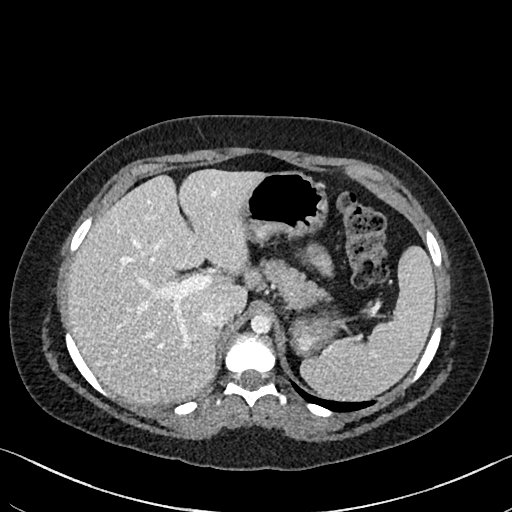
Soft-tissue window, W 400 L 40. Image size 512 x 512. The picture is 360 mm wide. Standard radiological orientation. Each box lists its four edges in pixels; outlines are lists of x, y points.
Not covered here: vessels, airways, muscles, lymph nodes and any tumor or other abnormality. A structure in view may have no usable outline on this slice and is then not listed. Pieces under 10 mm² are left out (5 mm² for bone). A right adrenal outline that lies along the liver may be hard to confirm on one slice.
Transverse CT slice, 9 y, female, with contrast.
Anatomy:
Liver: outline (208, 169) (263, 173) (248, 191) (241, 207) (247, 264) (241, 274) (233, 275) (206, 257) (198, 267) (183, 269) (181, 276) (185, 280) (195, 275) (229, 278) (245, 290) (245, 303) (237, 313) (217, 306) (203, 314) (203, 321) (216, 331) (217, 349) (213, 376) (202, 390) (172, 401) (137, 402) (100, 380) (76, 343) (68, 307) (74, 260) (92, 228) (126, 195) (163, 175) (173, 180) (177, 191) (189, 175) with a hole (178, 200) (192, 224) (193, 232) (187, 227) (179, 213). Spinal canal at left=241, top=369, right=261, bottom=390. Stomach: outline (272, 172) (302, 173) (322, 189) (327, 199) (327, 212) (325, 222) (319, 230) (305, 237) (279, 232) (266, 242) (250, 241) (242, 221) (244, 203) (257, 183); left=290, top=312, right=336, bottom=357. The pancreas is at outline (263, 258) (277, 258) (290, 264) (327, 291) (333, 297) (333, 300) (305, 309) (293, 310) (287, 305) (278, 288) (272, 282) (262, 290) (249, 290) (244, 282) (244, 272) (249, 266) (258, 266). The small intestine is at left=295, top=239, right=335, bottom=280. The spleen is at outline (411, 246) (418, 246) (425, 252) (434, 286) (431, 324) (418, 356) (400, 379) (374, 396) (344, 399) (320, 393) (303, 377) (301, 365) (309, 358) (329, 354) (335, 344) (366, 343) (376, 326) (395, 317) (400, 293) (398, 265). Left lung at outline (302, 393) (314, 398) (318, 398) (320, 400) (328, 400) (330, 402) (359, 402) (364, 403) (365, 405) (358, 409) (352, 409) (350, 411) (337, 411) (335, 409) (329, 409) (323, 405) (312, 402) (307, 399). The large intestine is at outline (345, 190) (354, 191) (360, 204) (377, 210) (386, 217) (386, 239) (383, 246) (389, 255) (390, 275) (385, 281) (375, 283) (366, 290) (358, 290) (350, 282) (352, 268) (346, 254) (345, 227) (336, 207) (338, 194). Bones at outline (68, 335) (73, 340) (82, 359) (95, 378) (101, 389) (100, 391) (95, 388) (84, 377) (76, 366) (70, 355) (66, 343) (66, 337); outline (87, 220) (90, 222) (89, 228) (79, 245) (73, 249) (71, 247) (71, 243) (74, 234) (78, 228); left=176, top=402, right=195, bottom=413; outline (230, 383) (235, 384) (248, 391) (254, 391) (263, 386) (271, 384) (275, 388) (276, 393) (267, 393) (262, 395) (251, 405) (242, 395) (238, 393) (226, 393) (226, 387); left=226, top=338, right=273, bottom=373; left=280, top=396, right=285, bottom=402; left=308, top=404, right=329, bottom=416; outline (437, 329) (439, 330) (439, 342) (437, 348) (425, 369) (418, 377) (415, 377) (420, 360) (426, 350) (432, 335); outline (428, 233) (433, 236) (439, 247) (441, 259) (438, 264) (436, 264) (432, 259) (428, 248) (426, 240). Skin surface: outline (212, 114) (301, 116) (357, 126) (403, 152) (425, 171) (447, 198) (467, 229) (485, 270) (493, 307) (493, 328) (487, 358) (475, 385) (459, 408) (441, 424) (410, 441) (345, 461) (299, 471) (232, 471) (193, 465) (106, 443) (61, 423) (31, 396) (12, 351) (10, 298) (20, 258) (36, 225) (72, 179) (117, 141) (166, 120).